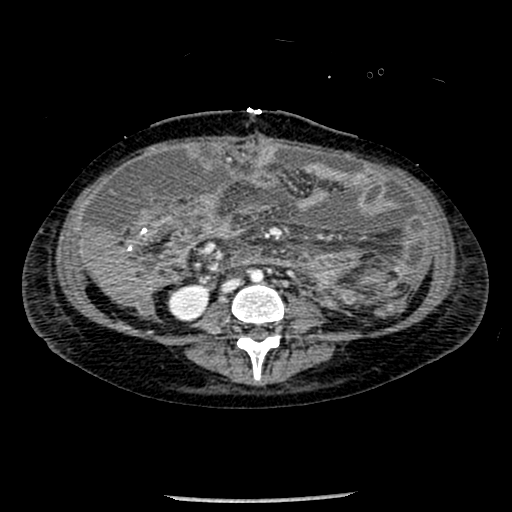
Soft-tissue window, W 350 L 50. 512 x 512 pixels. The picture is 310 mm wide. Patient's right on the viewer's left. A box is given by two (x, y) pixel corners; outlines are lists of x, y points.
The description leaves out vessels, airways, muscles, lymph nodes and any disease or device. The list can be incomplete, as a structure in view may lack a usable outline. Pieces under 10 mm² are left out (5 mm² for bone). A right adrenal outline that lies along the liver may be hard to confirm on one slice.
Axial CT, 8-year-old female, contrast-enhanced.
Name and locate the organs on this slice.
- Right kidney: (168, 284)-(208, 321); area 4.4 cm²
- Bone: (232, 285)-(284, 323); outline (276, 335) (279, 336) (279, 343) (276, 347) (271, 347) (265, 353) (261, 362) (260, 377) (259, 379) (256, 379) (253, 373) (253, 365) (251, 358) (244, 349) (240, 348) (237, 345) (237, 341) (241, 337) (247, 337) (255, 342) (261, 342) (267, 337) (272, 337)
- Body surface (skin): outline (243, 109) (290, 112) (386, 146) (414, 162) (442, 189) (477, 239) (488, 272) (488, 297) (483, 316) (463, 344) (402, 377) (348, 397) (290, 407) (219, 409) (171, 403) (132, 393) (66, 361) (45, 343) (31, 326) (24, 310) (22, 271) (36, 232) (78, 174) (115, 143) (160, 120) (195, 112)